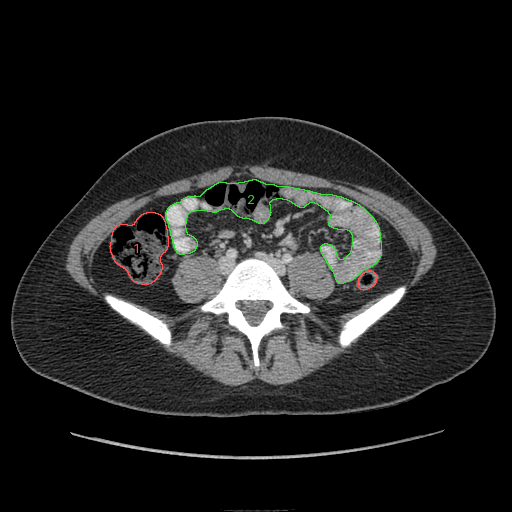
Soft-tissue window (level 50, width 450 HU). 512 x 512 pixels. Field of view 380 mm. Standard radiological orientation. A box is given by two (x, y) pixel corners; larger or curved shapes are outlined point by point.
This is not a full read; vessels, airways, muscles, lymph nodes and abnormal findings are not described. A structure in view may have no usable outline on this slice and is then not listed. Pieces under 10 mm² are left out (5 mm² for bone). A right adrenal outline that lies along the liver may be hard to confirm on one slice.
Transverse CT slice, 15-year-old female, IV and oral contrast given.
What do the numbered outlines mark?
1: large intestine
2: small intestine
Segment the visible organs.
- Large intestine: outline (146, 212) (155, 212) (163, 217) (167, 229) (168, 246) (160, 257) (162, 264) (160, 274) (151, 283) (141, 284) (133, 281) (127, 271) (114, 261) (109, 246) (112, 231) (117, 225) (131, 225) (141, 214); outline (367, 270) (373, 271) (377, 275) (377, 278) (373, 286) (363, 290) (358, 287) (358, 278) (362, 273)
- Small intestine: outline (252, 179) (341, 196) (359, 204) (379, 227) (379, 259) (353, 279) (338, 283) (320, 246) (324, 243) (332, 245) (342, 259) (351, 250) (351, 233) (329, 226) (330, 215) (316, 203) (299, 207) (281, 198) (269, 203) (271, 212) (264, 223) (239, 217) (228, 208) (216, 212) (191, 211) (185, 227) (187, 233) (196, 239) (197, 246) (190, 253) (176, 252) (165, 216) (170, 205) (187, 196) (199, 196) (218, 182) (237, 183)
- Bones: outline (109, 296) (119, 301) (128, 303) (160, 320) (161, 323) (164, 324) (169, 331) (169, 342) (162, 342) (154, 337) (137, 322) (129, 319) (113, 308) (107, 300) (107, 297); outline (250, 259) (265, 262) (276, 273) (286, 291) (309, 309) (306, 313) (300, 311) (280, 313) (280, 324) (264, 334) (259, 341) (257, 366) (254, 365) (249, 338) (228, 321) (229, 314) (226, 311) (215, 313) (202, 309) (220, 292) (235, 267) with a hole (238, 299) (268, 299) (273, 303) (273, 307) (258, 326) (252, 327) (236, 308) (234, 303); outline (400, 288) (403, 288) (403, 293) (398, 301) (390, 309) (381, 315) (373, 323) (370, 324) (348, 344) (344, 345) (341, 342) (341, 333) (343, 330) (346, 329) (345, 326) (351, 319) (377, 303) (381, 299) (388, 295) (391, 295)
- Skin surface: outline (263, 116) (313, 122) (357, 140) (394, 168) (450, 223) (478, 260) (493, 294) (493, 333) (482, 356) (464, 372) (412, 399) (342, 415) (152, 415) (98, 401) (35, 373) (24, 361) (16, 344) (12, 332) (12, 305) (27, 266) (58, 223) (111, 165) (145, 140) (196, 122)